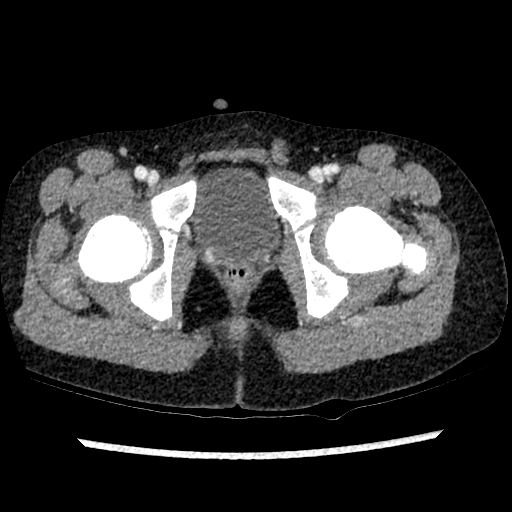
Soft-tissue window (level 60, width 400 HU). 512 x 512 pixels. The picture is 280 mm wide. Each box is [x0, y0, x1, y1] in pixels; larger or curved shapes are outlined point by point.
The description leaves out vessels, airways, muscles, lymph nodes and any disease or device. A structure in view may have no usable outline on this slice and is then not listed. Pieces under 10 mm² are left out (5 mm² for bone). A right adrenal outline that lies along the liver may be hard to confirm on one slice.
CT, axial slice, boy aged 9, contrast-enhanced.
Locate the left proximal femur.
Outline 349,206 362,206 372,210 393,228 405,243 424,246 427,255 423,271 414,273 402,264 359,273 341,270 328,255 324,238 332,218.
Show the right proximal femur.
Outline 109,215 127,216 144,226 151,240 152,254 147,267 137,275 118,281 96,281 84,273 79,265 78,256 92,225.
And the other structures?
- Urinary bladder: outline 217,167 252,169 262,179 279,229 279,243 269,254 244,263 210,263 203,258 195,233 197,191 203,174
- Rectum: [223, 265, 253, 299]
- Gonad (testis): [271, 138, 288, 154]
- Other bones: outline 190,180 196,185 192,212 180,226 179,231 168,229 177,236 171,272 172,314 160,321 131,301 129,287 157,269 164,260 163,240 159,233 162,228 156,225 152,217 152,199; outline 270,177 276,177 307,190 315,196 315,216 298,229 301,230 313,224 309,242 314,259 347,280 347,295 320,318 307,312 305,277 295,241 295,232 291,224 274,207 268,185
- Skin surface: outline 219,109 266,112 319,126 394,134 423,142 447,155 464,172 483,200 510,276 510,297 493,341 421,385 372,399 330,401 293,411 181,409 150,405 73,387 30,369 18,349 1,298 1,213 19,170 36,153 58,142 101,132 169,126